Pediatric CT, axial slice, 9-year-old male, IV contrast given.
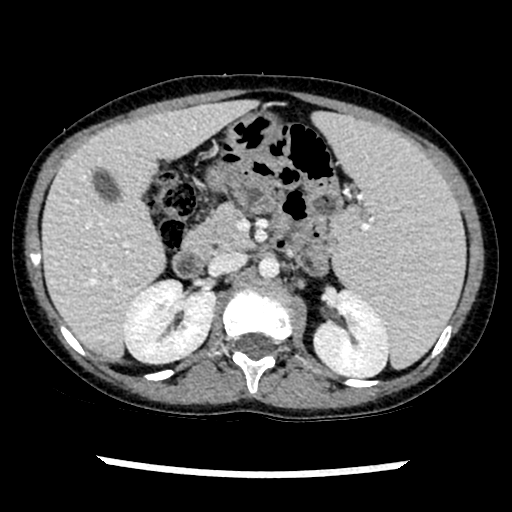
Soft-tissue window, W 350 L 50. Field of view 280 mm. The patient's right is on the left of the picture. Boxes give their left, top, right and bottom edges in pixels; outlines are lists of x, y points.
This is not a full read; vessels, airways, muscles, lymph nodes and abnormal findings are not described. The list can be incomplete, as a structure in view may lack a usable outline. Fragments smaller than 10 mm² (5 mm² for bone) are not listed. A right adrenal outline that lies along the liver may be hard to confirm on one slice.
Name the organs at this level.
Liver, gallbladder, right kidney, large intestine, duodenum, pancreas, stomach, small intestine, spinal canal, spleen and left kidney.
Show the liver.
Outline (236, 100) (257, 100) (259, 103) (180, 156) (168, 161) (157, 160) (157, 171) (141, 200) (162, 245) (165, 265) (153, 280) (134, 294) (125, 308) (121, 322) (123, 354) (117, 359) (109, 359) (92, 351) (55, 308) (45, 280) (42, 224) (57, 174) (75, 151) (109, 128) (173, 109) with a hole (94, 164) (105, 165) (118, 179) (124, 190) (124, 199) (119, 205) (104, 203) (92, 190) (88, 175); 68.5 cm².
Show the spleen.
Outline (317, 112) (353, 116) (402, 136) (431, 160) (455, 200) (465, 243) (465, 266) (457, 303) (429, 348) (405, 367) (395, 367) (390, 359) (388, 330) (380, 313) (348, 287) (334, 269) (333, 257) (338, 243) (347, 236) (368, 231) (373, 219) (364, 207) (359, 188) (314, 122) (312, 115); 65.5 cm².
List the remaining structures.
- Gallbladder: left=91, top=166, right=122, bottom=203; 2.5 cm²
- Right kidney: outline (165, 279) (177, 280) (185, 294) (212, 290) (215, 293) (213, 318) (203, 342) (187, 356) (170, 363) (144, 363) (134, 358) (125, 345) (124, 319) (130, 303) (140, 291); 18.0 cm²
- Large intestine: outline (164, 169) (170, 169) (181, 178) (192, 183) (198, 195) (197, 207) (189, 219) (182, 242) (172, 251) (168, 251) (164, 247) (158, 233) (156, 218) (151, 214) (145, 201) (146, 195) (157, 175); 8.5 cm²
- Duodenum: left=171, top=247, right=207, bottom=279; 2.4 cm²
- Pancreas: outline (225, 202) (231, 202) (239, 211) (240, 214) (235, 227) (251, 238) (253, 247) (246, 251) (219, 251) (210, 255) (201, 255) (190, 249) (184, 243) (190, 229) (211, 216) (217, 206); outline (352, 204) (356, 204) (359, 207) (359, 210) (363, 218) (363, 221) (359, 227) (359, 231) (343, 235) (337, 238) (333, 244) (331, 244) (330, 237) (332, 234) (333, 223) (336, 215); 9.1 cm²
- Stomach: outline (263, 111) (274, 114) (278, 119) (269, 139) (259, 150) (248, 157) (243, 171) (232, 183) (220, 190) (211, 188) (206, 178) (208, 169) (225, 152) (234, 152) (236, 150) (227, 135) (229, 127) (248, 114); 8.0 cm²
- Small intestine: left=220, top=139, right=233, bottom=151; outline (289, 121) (304, 122) (323, 138) (335, 164) (345, 204) (331, 223) (328, 244) (332, 252) (329, 272) (324, 278) (306, 275) (292, 259) (271, 248) (268, 219) (262, 214) (244, 212) (230, 192) (230, 186) (246, 170) (250, 157) (267, 145) (280, 124); 33.0 cm²
- Spinal canal: left=237, top=332, right=276, bottom=359
- Left kidney: outline (341, 290) (348, 290) (366, 301) (384, 323) (388, 339) (388, 358) (383, 369) (373, 376) (354, 378) (331, 370) (319, 359) (312, 345) (314, 331) (322, 323) (347, 328) (335, 306); 13.9 cm²
- Bones: left=32, top=254, right=39, bottom=262; left=62, top=329, right=82, bottom=352; left=148, top=370, right=171, bottom=379; left=224, top=292, right=291, bottom=339; outline (237, 352) (244, 354) (254, 361) (260, 360) (267, 356) (270, 356) (273, 359) (273, 364) (270, 367) (266, 368) (260, 375) (257, 387) (254, 391) (251, 391) (249, 389) (244, 371) (233, 359) (233, 356); left=348, top=380, right=373, bottom=387; left=433, top=329, right=449, bottom=353
- Skin surface: outline (198, 74) (307, 76) (356, 85) (411, 109) (452, 144) (485, 196) (495, 226) (499, 258) (497, 286) (485, 329) (474, 349) (453, 372) (419, 397) (385, 413) (366, 417) (325, 421) (282, 421) (247, 413) (178, 417) (129, 405) (103, 394) (72, 372) (43, 343) (22, 306) (12, 262) (14, 212) (30, 166) (53, 138) (103, 104) (164, 80)